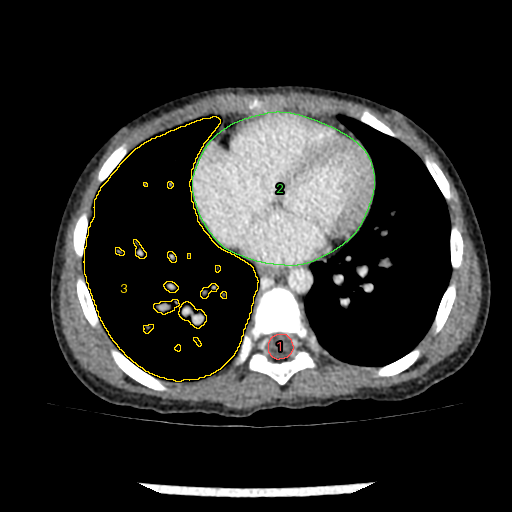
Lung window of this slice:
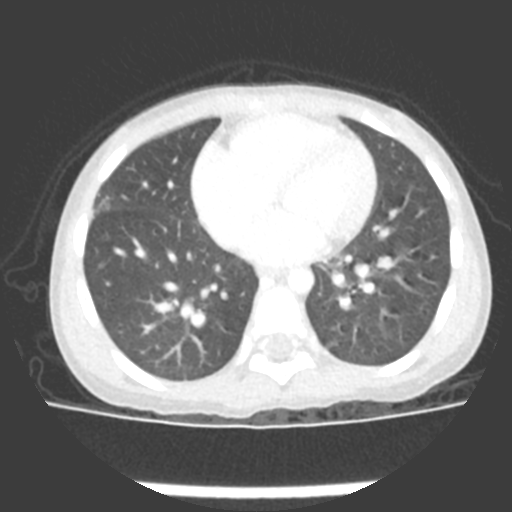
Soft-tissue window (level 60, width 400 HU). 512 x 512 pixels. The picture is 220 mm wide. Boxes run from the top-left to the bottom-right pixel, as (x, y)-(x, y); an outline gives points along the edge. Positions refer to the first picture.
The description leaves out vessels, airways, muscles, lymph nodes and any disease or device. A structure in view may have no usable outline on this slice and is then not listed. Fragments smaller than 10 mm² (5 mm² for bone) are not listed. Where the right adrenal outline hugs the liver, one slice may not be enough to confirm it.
Axial CT, 5 y, female, contrast-enhanced.
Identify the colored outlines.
1: spinal canal
2: heart
3: right lung
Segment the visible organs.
Spinal canal at outline (276, 334) (286, 334) (291, 339) (293, 349) (287, 357) (276, 359) (272, 357) (268, 352) (268, 342) (270, 338). The right lung is at outline (212, 116) (218, 117) (220, 123) (203, 144) (193, 164) (189, 182) (191, 200) (197, 220) (211, 239) (253, 267) (258, 280) (257, 290) (234, 355) (210, 375) (175, 381) (145, 371) (112, 340) (98, 316) (86, 282) (84, 248) (94, 216) (94, 199) (119, 164) (151, 138) with a hole (173, 299) (179, 304) (169, 312) (163, 314) (153, 307) (155, 303) with a hole (186, 301) (206, 316) (198, 328) (178, 313); about 51.9 cm² on this slice. Left lung at outline (344, 117) (356, 120) (408, 148) (421, 161) (441, 193) (449, 217) (451, 270) (435, 314) (423, 336) (404, 355) (382, 365) (351, 363) (333, 355) (318, 339) (306, 312) (306, 297) (314, 285) (312, 265) (316, 264) (323, 270) (325, 265) (332, 267) (331, 282) (338, 288) (347, 284) (344, 274) (336, 268) (343, 262) (350, 262) (352, 257) (341, 252) (366, 222) (378, 185) (374, 160) (362, 140) (341, 121) with a hole (375, 225) (388, 227) (390, 232) (380, 238) (372, 229) with a hole (384, 255) (389, 255) (396, 262) (388, 270) (375, 265) (377, 259) with a hole (357, 263) (370, 266) (372, 275) (368, 279) (375, 287) (371, 294) (357, 286) (359, 279) (353, 271) with a hole (346, 293) (352, 300) (348, 310) (341, 308) (337, 301) (339, 295); about 36.6 cm² on this slice. Heart: outline (276, 111) (299, 114) (346, 134) (365, 150) (374, 173) (371, 201) (356, 232) (333, 251) (297, 265) (256, 261) (224, 248) (202, 221) (192, 192) (192, 176) (198, 160) (217, 133) (244, 118); about 40.4 cm² on this slice. Esophagus: (256, 266)-(281, 276). Nipple region of the right breast at (112, 128)-(129, 141). The nipple region of the left breast is at (384, 111)-(416, 135). Skeleton at (73, 215)-(87, 255); (77, 280)-(97, 325); (98, 147)-(125, 180); outline (113, 351) (118, 352) (139, 369) (157, 380) (164, 387) (164, 389) (153, 389) (140, 383) (128, 375) (116, 363) (112, 354); (240, 337)-(251, 361); outline (299, 352) (305, 352) (311, 358) (314, 365) (313, 367) (306, 367) (293, 373) (283, 384) (280, 384) (271, 376) (265, 373) (250, 368) (250, 361) (252, 357) (256, 354) (265, 356) (266, 359) (271, 363) (280, 364) (283, 362) (289, 362) (293, 360); outline (278, 287) (288, 290) (297, 303) (300, 315) (299, 321) (306, 332) (304, 336) (301, 337) (295, 332) (287, 333) (275, 331) (271, 333) (260, 333) (255, 337) (252, 333) (255, 326) (256, 310) (261, 297) (266, 292); outline (366, 111) (384, 124) (394, 134) (391, 135) (385, 133) (363, 121) (361, 118) (364, 112); (378, 350)-(419, 376); (426, 160)-(450, 198); (436, 286)-(455, 331); (450, 228)-(463, 267). The outer skin contour is at outline (240, 86) (307, 86) (370, 100) (413, 122) (447, 157) (477, 220) (490, 281) (489, 307) (481, 337) (469, 358) (452, 374) (423, 392) (402, 400) (354, 400) (316, 408) (276, 409) (237, 418) (163, 414) (123, 407) (97, 396) (73, 372) (54, 330) (50, 290) (60, 223) (80, 176) (112, 136) (149, 110) (193, 93).